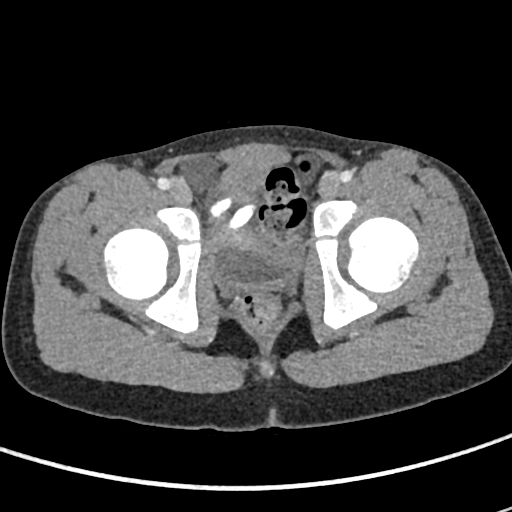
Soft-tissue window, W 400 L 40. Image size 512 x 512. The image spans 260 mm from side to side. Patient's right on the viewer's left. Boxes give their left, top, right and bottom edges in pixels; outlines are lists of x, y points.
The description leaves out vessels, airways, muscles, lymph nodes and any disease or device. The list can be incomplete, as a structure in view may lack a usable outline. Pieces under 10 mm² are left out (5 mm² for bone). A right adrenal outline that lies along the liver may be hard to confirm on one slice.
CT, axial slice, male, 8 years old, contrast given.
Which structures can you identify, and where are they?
[{"structure": "right femoral head", "location": ["outline (136, 227) (146, 228) (158, 234) (168, 250) (165, 284) (155, 295) (140, 300) (124, 297) (110, 286) (104, 263) (104, 248) (109, 239) (123, 230)"]},
{"structure": "urinary bladder", "location": ["outline (232, 231) (251, 234) (297, 257) (301, 263) (301, 271) (294, 286) (279, 291) (222, 293) (210, 272) (208, 245) (214, 235)", "left=232, top=189, right=255, bottom=205"]},
{"structure": "small intestine", "location": ["outline (229, 166) (258, 168) (262, 171) (262, 175) (255, 191) (242, 187) (236, 187) (231, 191) (232, 201) (236, 206) (255, 204) (250, 221) (243, 227) (220, 230) (216, 228) (214, 217) (209, 209) (219, 196) (218, 184) (220, 176)"]},
{"structure": "rectum", "location": ["outline (254, 293) (271, 294) (277, 296) (281, 301) (282, 309) (280, 319) (275, 329) (265, 337) (260, 337) (253, 333) (243, 323) (235, 311) (235, 305) (243, 295)"]},
{"structure": "large intestine", "location": ["outline (307, 153) (318, 158) (319, 169) (306, 187) (307, 252) (302, 261) (292, 251) (276, 246) (268, 240) (258, 223) (257, 202) (260, 181) (269, 169) (275, 166) (290, 166) (297, 156)"]},
{"structure": "left femoral head", "location": ["outline (376, 217) (386, 217) (404, 224) (414, 234) (418, 243) (418, 254) (411, 264) (407, 279) (398, 288) (388, 292) (366, 289) (358, 284) (348, 271) (351, 233) (364, 221)"]},
{"structure": "other bones", "location": ["outline (174, 207) (192, 211) (199, 225) (199, 239) (196, 241) (200, 245) (200, 255) (195, 278) (198, 324) (194, 330) (185, 333) (156, 321) (145, 312) (177, 281) (180, 274) (178, 246) (196, 241) (180, 239) (158, 217) (160, 210)", "outline (333, 200) (351, 201) (355, 204) (356, 208) (352, 213) (352, 216) (343, 225) (336, 235) (317, 236) (315, 234) (314, 229) (315, 209) (320, 204)", "outline (323, 239) (334, 239) (337, 242) (336, 264) (342, 279) (376, 304) (376, 308) (372, 312) (338, 328) (333, 328) (324, 321) (324, 281) (316, 248) (316, 242)"]},
{"structure": "outer skin contour", "location": ["outline (262, 125) (300, 126) (398, 144) (432, 156) (455, 170) (475, 192) (510, 258) (510, 370) (458, 395) (376, 419) (318, 429) (264, 429) (245, 433) (167, 430) (95, 417) (42, 399) (23, 388) (1, 359) (1, 294) (20, 226) (35, 200) (62, 177) (96, 160) (146, 150) (212, 130)"]}]